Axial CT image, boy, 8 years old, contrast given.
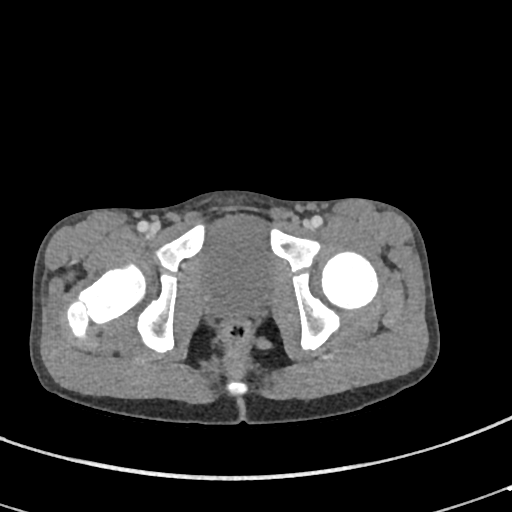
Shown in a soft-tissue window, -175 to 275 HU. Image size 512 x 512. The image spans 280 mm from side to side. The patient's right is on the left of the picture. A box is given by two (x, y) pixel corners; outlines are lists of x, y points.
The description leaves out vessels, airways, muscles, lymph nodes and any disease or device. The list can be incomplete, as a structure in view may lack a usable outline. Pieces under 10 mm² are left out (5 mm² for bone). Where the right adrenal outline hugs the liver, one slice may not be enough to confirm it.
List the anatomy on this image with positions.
The right proximal femur is at outline (132, 263) (141, 271) (145, 279) (146, 291) (141, 300) (124, 313) (103, 323) (97, 324) (90, 318) (85, 328) (86, 337) (75, 337) (67, 318) (68, 307) (78, 299) (82, 290) (94, 283) (104, 273) (114, 268) (122, 269); 9.7 cm². Urinary bladder: outline (230, 215) (254, 216) (267, 224) (268, 296) (264, 311) (256, 315) (215, 313) (204, 297) (200, 268) (208, 228) (217, 218); 18.8 cm². Rectum at (219, 317)-(253, 380); 5.6 cm². Left femoral head: outline (346, 251) (355, 252) (365, 257) (373, 266) (378, 280) (378, 287) (374, 297) (365, 305) (354, 309) (345, 309) (331, 303) (325, 296) (321, 284) (322, 270) (326, 262) (336, 254); 8.0 cm². The other bones are at (138, 274)-(175, 351); outline (196, 226) (201, 226) (203, 228) (203, 241) (201, 247) (195, 254) (182, 259) (178, 263) (175, 271) (170, 271) (160, 261) (158, 257) (158, 251) (166, 244) (172, 242); (230, 383)-(245, 392); outline (275, 229) (290, 236) (311, 240) (319, 245) (319, 248) (309, 265) (295, 271) (292, 269) (286, 259) (280, 257) (274, 252) (271, 245) (271, 233); outline (300, 274) (307, 275) (307, 283) (310, 293) (331, 310) (339, 320) (337, 328) (323, 343) (314, 349) (305, 349) (302, 346) (302, 323) (293, 282) (294, 277). Skin surface: outline (220, 190) (245, 190) (290, 201) (365, 198) (388, 204) (406, 214) (417, 227) (425, 246) (439, 328) (439, 350) (429, 372) (412, 387) (357, 411) (273, 425) (192, 425) (148, 421) (85, 407) (51, 393) (38, 380) (30, 358) (34, 264) (50, 229) (64, 218) (86, 210) (155, 209).